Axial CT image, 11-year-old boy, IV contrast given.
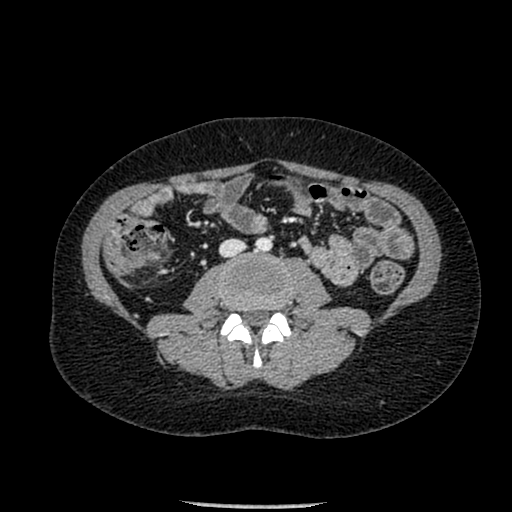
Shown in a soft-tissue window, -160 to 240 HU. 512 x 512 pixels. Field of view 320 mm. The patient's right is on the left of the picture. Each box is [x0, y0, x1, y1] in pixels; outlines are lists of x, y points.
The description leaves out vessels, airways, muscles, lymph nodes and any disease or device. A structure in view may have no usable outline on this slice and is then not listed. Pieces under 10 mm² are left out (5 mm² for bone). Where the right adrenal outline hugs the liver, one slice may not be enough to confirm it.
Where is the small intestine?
Outline 246,172 254,172 255,176 239,199 265,216 271,226 258,235 242,233 231,228 217,213 205,213 203,205 207,198 203,195 177,193 170,201 157,205 152,214 140,214 129,209 136,202 163,187 205,181 221,182; outline 275,175 295,175 304,182 353,186 387,201 396,209 401,225 413,240 412,255 404,261 379,255 359,272 352,283 343,286 332,284 310,263 298,244 300,236 303,234 311,244 319,246 329,235 348,240 356,229 377,226 371,224 362,211 347,209 340,212 323,201 313,204 310,215 300,215 292,209 288,191 272,181.
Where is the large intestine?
Outline 124,212 160,222 171,233 175,248 163,261 137,273 115,275 107,265 104,256 104,243 111,223; [369, 260, 404, 294].
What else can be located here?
Bones: [221, 314, 250, 342]; [254, 352, 261, 366]; [262, 314, 290, 343]
Skin surface: outline 271,116 324,120 378,138 415,160 453,200 473,243 481,285 477,332 461,371 438,398 418,413 389,427 351,437 311,438 263,430 179,436 132,425 98,409 63,379 54,363 49,343 54,256 70,211 106,169 152,140 211,120